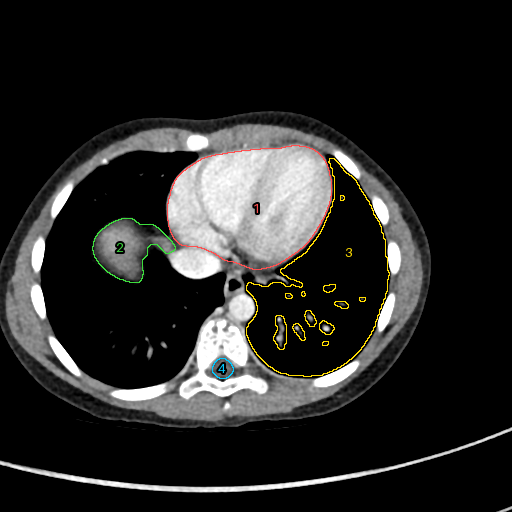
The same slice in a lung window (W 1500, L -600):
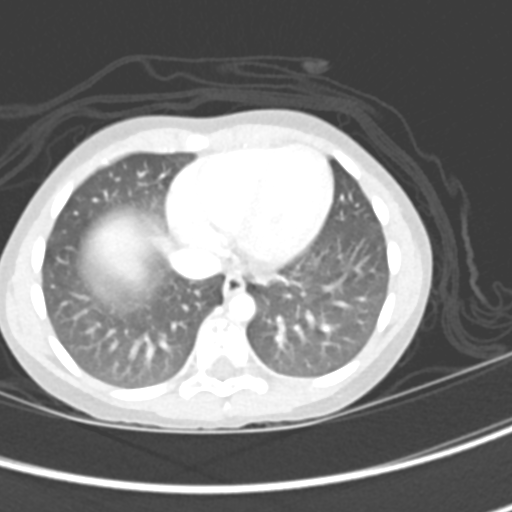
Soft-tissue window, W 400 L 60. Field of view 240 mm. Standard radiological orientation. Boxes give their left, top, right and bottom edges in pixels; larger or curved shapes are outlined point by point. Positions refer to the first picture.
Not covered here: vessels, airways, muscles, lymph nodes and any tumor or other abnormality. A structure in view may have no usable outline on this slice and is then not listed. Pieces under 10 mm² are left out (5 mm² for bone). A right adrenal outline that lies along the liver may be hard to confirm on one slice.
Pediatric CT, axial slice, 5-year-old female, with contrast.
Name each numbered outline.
1: heart
2: liver
3: left lung
4: spinal canal
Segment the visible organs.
Spinal canal: left=212, top=358, right=233, bottom=378. Right lung at outline (135, 152) (190, 152) (194, 158) (171, 180) (160, 214) (132, 207) (115, 210) (101, 218) (89, 232) (83, 247) (82, 271) (93, 292) (104, 301) (111, 301) (113, 306) (126, 294) (132, 298) (148, 294) (156, 284) (154, 267) (162, 260) (169, 269) (191, 282) (223, 275) (223, 301) (202, 320) (189, 354) (170, 377) (149, 385) (124, 387) (85, 371) (62, 344) (48, 316) (42, 288) (42, 265) (54, 223) (72, 193) (98, 169) with a hole (145, 333) (156, 346) (149, 368) (143, 363) (143, 343) (132, 360) (128, 357) (133, 342) with a hole (162, 333) (166, 335) (169, 352) (157, 345). Left lung: outline (329, 158) (334, 158) (356, 180) (379, 221) (389, 272) (387, 291) (371, 334) (351, 359) (322, 375) (288, 375) (268, 366) (248, 340) (246, 327) (257, 306) (246, 285) (248, 282) (262, 286) (272, 282) (286, 286) (302, 285) (283, 275) (280, 269) (307, 250) (330, 211) (334, 177) with a hole (307, 310) (316, 321) (313, 326) (305, 319) with a hole (277, 315) (283, 317) (286, 325) (286, 342) (282, 349) (273, 339) with a hole (323, 320) (334, 328) (329, 334) (319, 328). Heart at outline (291, 145) (317, 151) (325, 160) (331, 179) (331, 196) (325, 215) (309, 241) (297, 252) (276, 265) (252, 269) (224, 260) (203, 248) (181, 245) (173, 238) (168, 226) (167, 203) (174, 180) (183, 170) (201, 158) (215, 154). Esophagus at left=225, top=274, right=243, bottom=297. The liver is at outline (121, 218) (132, 218) (140, 224) (155, 225) (175, 246) (173, 251) (165, 253) (156, 244) (151, 244) (147, 248) (147, 255) (142, 260) (143, 274) (139, 282) (125, 281) (110, 274) (98, 263) (93, 254) (92, 246) (97, 233) (109, 223). Skeleton: left=31, top=285, right=45, bottom=316; left=32, top=239, right=43, bottom=269; left=50, top=338, right=78, bottom=374; left=52, top=185, right=71, bottom=214; left=113, top=385, right=164, bottom=400; outline (220, 320) (225, 322) (226, 327) (234, 326) (239, 330) (247, 347) (247, 357) (245, 362) (240, 365) (222, 353) (209, 364) (204, 371) (205, 374) (220, 381) (248, 375) (263, 381) (266, 388) (263, 392) (242, 388) (228, 395) (217, 395) (207, 390) (200, 390) (189, 397) (184, 397) (180, 393) (182, 384) (198, 372) (196, 350) (202, 329) (208, 322); left=187, top=136, right=207, bottom=149; outline (353, 362) (357, 364) (355, 369) (349, 375) (337, 383) (323, 387) (315, 384) (315, 381) (318, 378) (330, 374); left=336, top=152, right=358, bottom=175; left=373, top=198, right=388, bottom=222; left=378, top=295, right=394, bottom=329; left=388, top=243, right=400, bottom=271. The outer skin contour is at outline (255, 111) (294, 112) (334, 128) (387, 173) (413, 208) (427, 239) (430, 275) (421, 315) (400, 355) (365, 392) (328, 413) (204, 431) (176, 431) (99, 418) (49, 392) (22, 365) (1, 338) (0, 330) (1, 249) (35, 195) (78, 147) (117, 124) (147, 117) (215, 118).